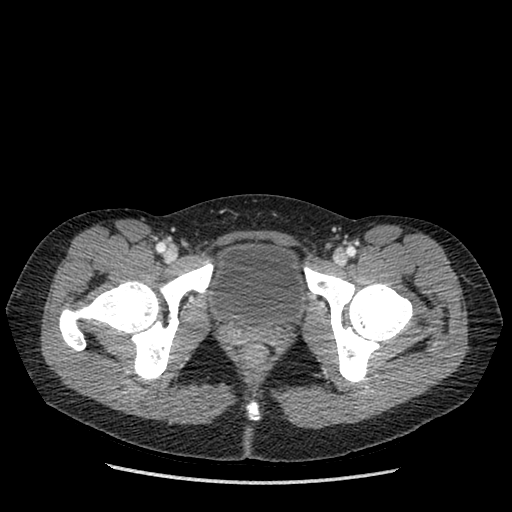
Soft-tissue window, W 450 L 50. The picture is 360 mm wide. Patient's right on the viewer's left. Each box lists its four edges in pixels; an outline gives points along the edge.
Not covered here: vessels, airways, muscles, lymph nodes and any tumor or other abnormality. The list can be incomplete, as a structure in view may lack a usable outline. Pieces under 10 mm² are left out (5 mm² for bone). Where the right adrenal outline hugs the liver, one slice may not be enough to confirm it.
CT, axial slice, 16 y, female, IV and oral contrast given.
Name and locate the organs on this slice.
Urinary bladder: outline (240, 244) (277, 246) (296, 254) (305, 300) (299, 320) (292, 324) (252, 325) (225, 321) (214, 315) (209, 295) (219, 252); about 33.5 cm² on this slice
Rectum: left=238, top=343, right=268, bottom=374; about 3.7 cm² on this slice
Uterus and cervix: left=241, top=327, right=284, bottom=344; about 3.1 cm² on this slice
Right proximal femur: outline (127, 282) (139, 282) (152, 291) (157, 302) (157, 313) (152, 322) (141, 330) (130, 332) (103, 320) (79, 317) (74, 323) (83, 335) (85, 346) (81, 350) (70, 346) (60, 328) (62, 313) (65, 310) (71, 312) (83, 310) (101, 294); about 16.3 cm² on this slice
Left proximal femur: outline (371, 285) (385, 285) (391, 288) (408, 300) (411, 306) (411, 315) (405, 325) (387, 339) (372, 340) (362, 336) (355, 329) (350, 318) (350, 305) (354, 296); about 13.1 cm² on this slice
Other bones: outline (205, 262) (212, 265) (210, 279) (205, 291) (200, 292) (191, 289) (178, 302) (176, 314) (178, 324) (171, 340) (165, 369) (154, 379) (144, 379) (135, 372) (136, 354) (132, 336) (145, 329) (155, 319) (161, 323) (163, 328) (168, 326) (172, 313) (160, 289) (177, 278) (179, 274) (201, 267); left=247, top=402, right=259, bottom=419; outline (305, 267) (320, 273) (338, 276) (354, 285) (354, 295) (341, 311) (341, 323) (344, 328) (352, 326) (362, 337) (375, 341) (380, 346) (367, 360) (364, 377) (368, 379) (351, 382) (340, 372) (340, 360) (330, 323) (330, 305) (322, 295) (316, 294) (312, 297) (313, 294) (306, 280)
Outer skin contour: outline (239, 194) (286, 196) (349, 218) (416, 218) (443, 228) (459, 240) (483, 271) (501, 316) (491, 354) (467, 398) (449, 413) (392, 441) (340, 457) (293, 463) (213, 461) (159, 453) (116, 439) (50, 405) (24, 363) (8, 318) (12, 290) (38, 244) (57, 226) (86, 212) (128, 208) (150, 214) (169, 214) (200, 202)